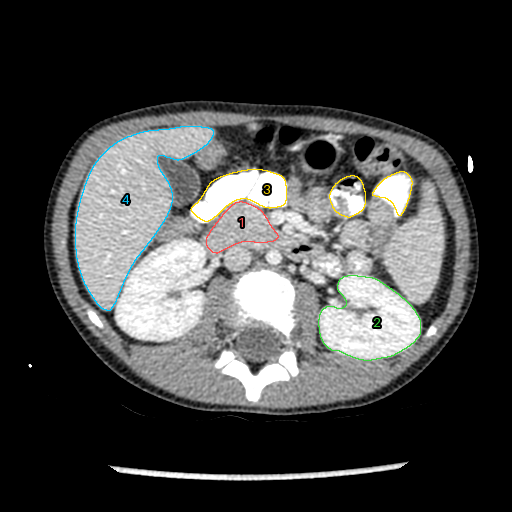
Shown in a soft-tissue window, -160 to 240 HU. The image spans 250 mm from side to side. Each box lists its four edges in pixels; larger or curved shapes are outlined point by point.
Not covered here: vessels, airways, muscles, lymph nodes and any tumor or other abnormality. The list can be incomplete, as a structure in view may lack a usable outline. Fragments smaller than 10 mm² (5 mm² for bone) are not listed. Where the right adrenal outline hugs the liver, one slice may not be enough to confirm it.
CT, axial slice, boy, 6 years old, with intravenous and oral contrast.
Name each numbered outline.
1: pancreas
2: left kidney
3: small intestine
4: liver
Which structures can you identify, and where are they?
- Spinal canal: left=236, top=326, right=278, bottom=358
- Liver: outline (180, 126) (208, 127) (213, 130) (213, 135) (206, 145) (182, 159) (157, 157) (158, 166) (171, 188) (170, 209) (131, 266) (111, 309) (103, 309) (84, 284) (76, 258) (76, 216) (88, 175) (98, 158) (117, 141) (143, 131)
- Gallbladder: left=162, top=160, right=199, bottom=203
- Spleen: outline (425, 178) (433, 185) (443, 232) (443, 256) (431, 292) (423, 301) (416, 302) (403, 292) (391, 276) (383, 259) (383, 252) (388, 241) (400, 227) (417, 214) (418, 184)
- Stomach: left=302, top=139, right=336, bottom=169
- Pancreas: outline (239, 201) (246, 202) (260, 209) (278, 237) (273, 241) (267, 242) (242, 241) (217, 253) (212, 252) (206, 245) (207, 235) (222, 214) (232, 204)
- Small intestine: outline (247, 169) (262, 169) (281, 175) (286, 185) (285, 203) (281, 206) (269, 208) (249, 199) (241, 198) (227, 205) (208, 221) (200, 219) (191, 211) (191, 207) (198, 201) (211, 181) (223, 175); left=329, top=175, right=365, bottom=217; outline (399, 171) (406, 172) (410, 176) (412, 181) (409, 198) (401, 215) (397, 214) (393, 204) (389, 200) (384, 197) (372, 195) (372, 192) (376, 186) (384, 178)
- Large intestine: left=253, top=117, right=307, bottom=151; outline (378, 198) (388, 202) (392, 207) (396, 220) (396, 229) (381, 247) (379, 258) (375, 259) (359, 251) (345, 247) (340, 240) (340, 232) (344, 226) (353, 219) (368, 221) (370, 219) (368, 204) (372, 200); left=351, top=132, right=403, bottom=180
- Right kidney: outline (179, 239) (196, 240) (205, 252) (201, 266) (188, 277) (192, 286) (203, 292) (205, 297) (201, 317) (188, 331) (171, 341) (143, 340) (128, 335) (117, 323) (114, 309) (133, 269) (156, 248)
- Left kidney: outline (347, 275) (375, 278) (404, 298) (420, 319) (420, 334) (415, 341) (394, 355) (371, 360) (358, 359) (328, 348) (320, 337) (319, 314) (326, 306) (341, 308) (346, 304) (337, 284) (340, 278)
- Bones: left=88, top=311, right=102, bottom=327; outline (224, 352) (231, 352) (234, 359) (243, 363) (253, 376) (256, 376) (267, 365) (278, 363) (282, 354) (291, 352) (295, 357) (298, 372) (294, 376) (289, 372) (289, 379) (274, 381) (264, 386) (257, 401) (254, 402) (246, 397) (245, 388) (237, 378) (223, 373) (222, 368) (215, 366); outline (262, 270) (272, 271) (280, 277) (289, 280) (293, 287) (294, 298) (291, 305) (292, 309) (289, 312) (292, 314) (294, 325) (287, 334) (245, 310) (239, 303) (240, 300) (234, 296) (240, 278) (250, 272)
- Skin surface: outline (187, 100) (318, 105) (351, 110) (416, 130) (437, 142) (452, 158) (464, 180) (475, 215) (477, 280) (459, 326) (436, 357) (411, 381) (368, 405) (324, 413) (263, 415) (201, 411) (165, 401) (134, 386) (103, 363) (86, 344) (61, 307) (46, 267) (44, 221) (56, 174) (72, 145) (96, 123) (130, 110)